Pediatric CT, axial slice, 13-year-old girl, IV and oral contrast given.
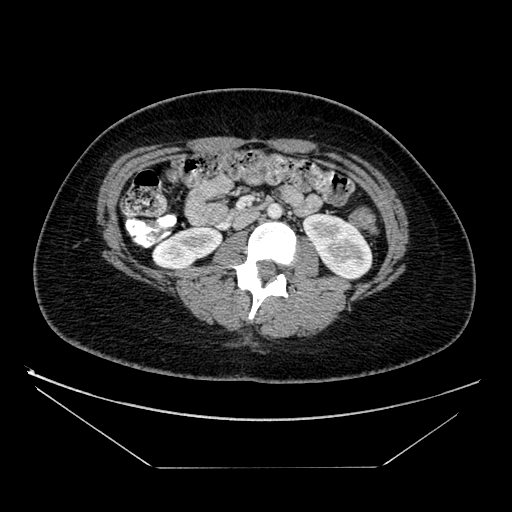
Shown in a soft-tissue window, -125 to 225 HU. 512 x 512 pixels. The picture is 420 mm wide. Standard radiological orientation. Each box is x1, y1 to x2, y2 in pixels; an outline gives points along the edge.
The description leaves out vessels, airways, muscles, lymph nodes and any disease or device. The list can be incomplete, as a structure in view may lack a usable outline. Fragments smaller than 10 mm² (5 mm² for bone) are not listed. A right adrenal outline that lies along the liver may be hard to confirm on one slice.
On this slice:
- Duodenum: outline [265, 193, 271, 195, 271, 201, 265, 208, 259, 211, 247, 213, 236, 217, 227, 229, 220, 229, 216, 227, 216, 225, 224, 218, 231, 208, 235, 208, 240, 211, 249, 210, 257, 206, 262, 201]
- Small intestine: x1=184 y1=174 x2=234 y2=225; x1=244 y1=176 x2=263 y2=184; outline [284, 184, 291, 185, 304, 197, 311, 193, 317, 195, 322, 201, 321, 206, 312, 213, 303, 217, 298, 217, 294, 213, 293, 208, 281, 199, 276, 193, 276, 188]
- Large intestine: outline [148, 168, 153, 168, 158, 173, 161, 191, 165, 197, 165, 211, 176, 217, 176, 223, 171, 234, 155, 243, 142, 246, 128, 233, 124, 224, 126, 219, 121, 213, 119, 205, 136, 173]; outline [256, 148, 262, 148, 268, 154, 278, 152, 311, 160, 326, 170, 346, 175, 354, 182, 355, 187, 347, 200, 336, 206, 328, 203, 314, 190, 303, 193, 285, 181, 270, 184, 260, 174, 234, 180, 220, 172, 191, 187, 172, 181, 166, 174, 168, 163, 174, 158]; x1=349 y1=204 x2=379 y2=235
- Right kidney: x1=152 y1=227 x2=221 y2=269
- Left kidney: outline [317, 213, 343, 220, 362, 236, 371, 252, 371, 265, 362, 275, 352, 279, 342, 277, 323, 261, 303, 226, 303, 222, 307, 217]
- Skeleton: outline [267, 222, 279, 222, 286, 225, 293, 232, 296, 239, 292, 260, 289, 263, 280, 263, 271, 258, 258, 260, 255, 263, 257, 277, 261, 287, 264, 288, 282, 274, 285, 278, 287, 296, 267, 296, 259, 305, 253, 317, 250, 318, 248, 316, 252, 308, 253, 295, 248, 289, 243, 290, 238, 285, 235, 266, 243, 264, 247, 259, 248, 241, 254, 230]
- Outer skin contour: outline [218, 88, 275, 88, 334, 100, 378, 123, 412, 154, 453, 207, 473, 255, 473, 308, 465, 328, 448, 347, 413, 365, 371, 377, 334, 383, 277, 385, 255, 381, 192, 381, 144, 373, 85, 353, 52, 330, 36, 299, 32, 276, 34, 253, 46, 215, 73, 165, 99, 134, 121, 118, 167, 98]